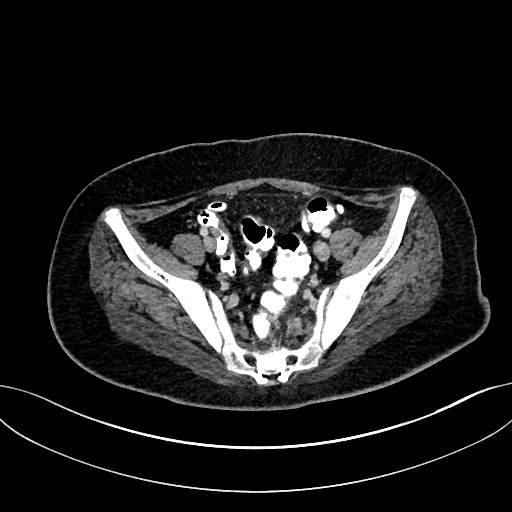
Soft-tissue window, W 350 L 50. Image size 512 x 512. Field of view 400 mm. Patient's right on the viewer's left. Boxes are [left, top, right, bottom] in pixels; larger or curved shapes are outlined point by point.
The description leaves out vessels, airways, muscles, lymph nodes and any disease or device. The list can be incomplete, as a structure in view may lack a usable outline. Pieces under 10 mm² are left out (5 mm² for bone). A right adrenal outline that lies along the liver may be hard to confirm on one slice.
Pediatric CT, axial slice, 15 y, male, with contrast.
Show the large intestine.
Outline 214,200 222,200 226,204 226,208 218,214 240,260 244,257 246,246 238,228 243,214 255,215 270,226 274,230 274,239 284,232 295,232 309,251 310,268 299,293 277,319 265,341 257,339 251,319 270,280 276,245 273,244 252,275 235,279 223,273 216,255 217,240 197,220 199,212; [300, 195, 343, 235].
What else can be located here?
- Bones: outline 403,188 411,189 414,199 394,254 368,282 349,321 338,336 321,349 316,364 292,371 284,382 278,379 280,372 263,373 261,375 267,381 260,384 249,374 229,369 228,359 222,350 217,351 206,339 170,289 142,271 128,257 106,221 106,213 116,209 151,261 170,275 198,284 214,322 217,317 210,292 217,297 235,343 245,351 242,355 244,361 257,373 255,353 263,355 282,348 298,350 311,339 318,321 318,302 327,288 321,311 322,321 326,321 327,306 340,281 361,271 383,247 with a hole 220,332 225,340 223,348 221,347 with a hole 289,354 295,354 298,361 287,367 285,358
- Skin surface: outline 287,133 342,136 410,152 427,160 451,179 465,200 475,230 481,287 489,304 489,320 482,333 433,365 387,387 283,411 220,411 189,407 115,385 74,362 52,330 47,284 60,226 77,195 102,174 148,154 186,144 247,140